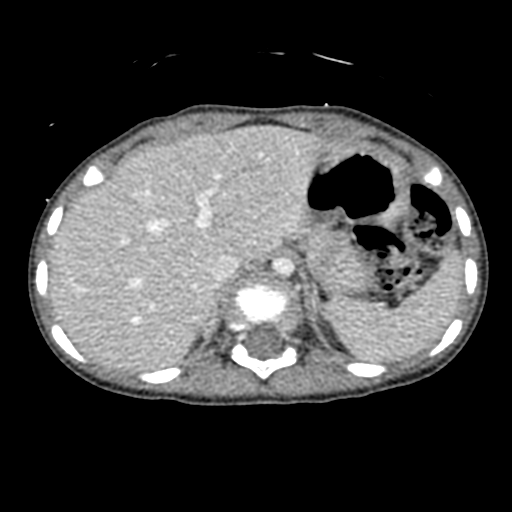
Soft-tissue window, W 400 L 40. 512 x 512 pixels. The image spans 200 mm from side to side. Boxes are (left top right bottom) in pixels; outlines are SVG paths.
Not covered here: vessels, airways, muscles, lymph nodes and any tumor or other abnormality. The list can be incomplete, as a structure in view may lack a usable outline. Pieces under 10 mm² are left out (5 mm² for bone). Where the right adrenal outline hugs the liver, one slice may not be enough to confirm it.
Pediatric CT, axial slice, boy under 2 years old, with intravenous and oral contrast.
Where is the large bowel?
Outline M414 180L432 185L447 201L454 220V242L442 256L427 252L421 254L426 267L421 281L391 294L379 295L366 279L347 226L389 217L400 202L404 181Z; area 11.5 cm².
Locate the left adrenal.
At (310 280 321 314).
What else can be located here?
Liver: outline M249 125L292 128L350 141L355 145L313 162L302 191V204L310 220L301 230L256 259L220 257L213 262V302L181 357L165 367L134 373L110 371L92 362L68 339L50 302L51 251L66 212L86 190L106 180L123 160L141 150Z; area 65.7 cm²
Right adrenal: outline M219 288L221 289L217 302L216 316L210 329L203 336L206 320L215 303L216 290Z
Vertebral canal: (244 323 284 359)
Pancreas: (303 222 350 255); area 1.5 cm²
Stomach: outline M367 146L385 154L400 172L402 190L396 206L381 217L365 220L314 218L304 203L306 183L312 168L325 158Z; (307 248 365 293); area 12.2 cm²
Spleen: outline M456 249L463 258V286L451 321L438 340L427 349L395 362L376 363L353 356L328 319L326 301L334 296H345L396 310L430 282L444 258Z; area 12.0 cm²
Bone: (36 261 47 294); (47 207 62 234); outline M55 325H57L61 329L76 351L83 358L82 361L69 354L55 340L52 334V327Z; (83 166 102 185); (141 368 179 383); outline M238 344L246 350L247 355L249 357L255 358L260 361L276 359L281 357L289 347L292 348L295 352V361L290 365L275 369L266 377L263 378L250 368L241 365L232 358V350Z; (236 285 285 321); (348 363 384 376); (424 168 441 185); outline M455 320H459L461 322V327L458 333L449 344L432 355V350L440 343L446 330Z; (455 207 470 235); (465 259 477 293)
Body surface (skin): outline M202 104L336 105L352 108L408 134L447 164L462 184L477 214L488 260L487 290L479 319L468 340L447 364L413 383L355 398L320 403L210 406L136 398L108 391L81 378L55 355L36 323L28 292L30 246L48 200L77 165L127 129L150 118Z